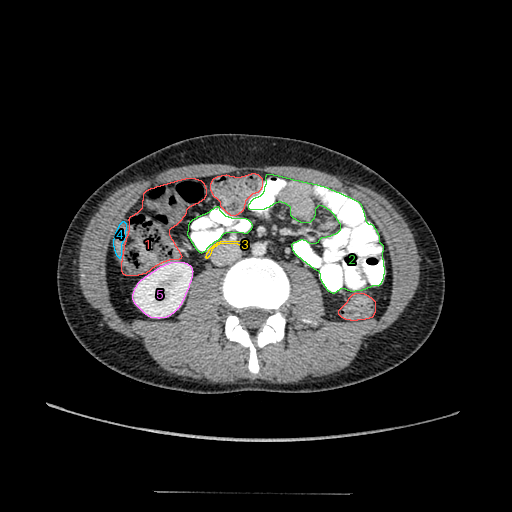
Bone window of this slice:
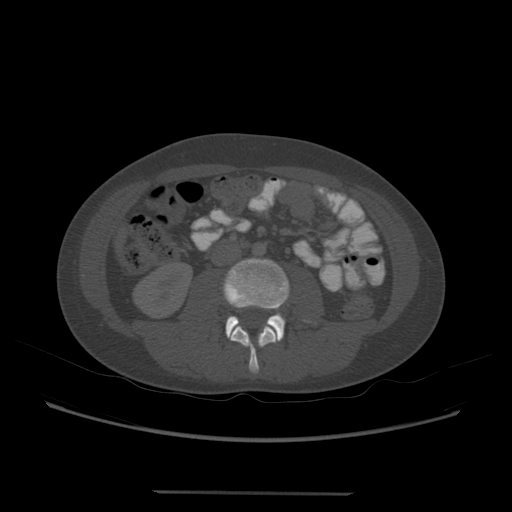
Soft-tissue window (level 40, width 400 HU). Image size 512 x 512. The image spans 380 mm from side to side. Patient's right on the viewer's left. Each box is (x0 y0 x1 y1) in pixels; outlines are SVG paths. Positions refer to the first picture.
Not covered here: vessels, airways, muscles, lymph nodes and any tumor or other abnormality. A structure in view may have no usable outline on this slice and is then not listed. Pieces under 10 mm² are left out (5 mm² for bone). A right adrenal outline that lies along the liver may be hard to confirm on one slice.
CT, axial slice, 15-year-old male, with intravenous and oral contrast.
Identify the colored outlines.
1: large intestine
2: small intestine
3: duodenum
4: liver
5: right kidney
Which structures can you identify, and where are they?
The liver is at (113 221 126 258). The duodenum is at outline M220 241H247L249 243V246L243 247L236 243H220L212 249L210 255L206 258L205 256L208 250L214 244Z. The small intestine is at outline M216 206H218L226 216L248 219L251 222L252 227L247 233H224L218 240L201 253L195 248L187 235L188 224L192 219L208 212Z; outline M266 174L324 186L358 201L366 221L374 226L383 245L384 274L381 283L362 290L341 288L334 293L328 291L319 272L298 257L291 244L300 239L315 243L321 237L336 233L340 224L321 205L315 209L310 222L293 218L290 207L280 201L264 209H249L250 201L264 190Z. Large intestine at outline M185 178L201 180L205 185L206 195L204 199L190 206L182 219L169 230L181 258L164 261L146 273L123 274L121 261L129 230L128 219L142 207L143 193L150 188Z; (210 173 262 215); (338 293 375 320). Right kidney at (132 262 193 318). Bones at outline M248 258L257 261L271 260L282 269L289 284V293L278 308L268 309L258 306L238 308L225 299L223 285L228 271L238 262Z; outline M231 315L235 316L238 319V324L247 332L249 339L255 348L259 366L257 372L255 373L251 371L248 367L250 357L249 347L244 346L239 342L230 340L225 333L226 320Z; (257 313 285 347). Skin surface: outline M212 134L274 136L323 146L368 167L411 204L429 228L443 267V300L439 316L428 337L414 353L379 375L325 391L241 390L204 395L181 393L130 379L107 367L86 350L68 325L58 294V260L72 220L99 187L130 164L176 142Z.